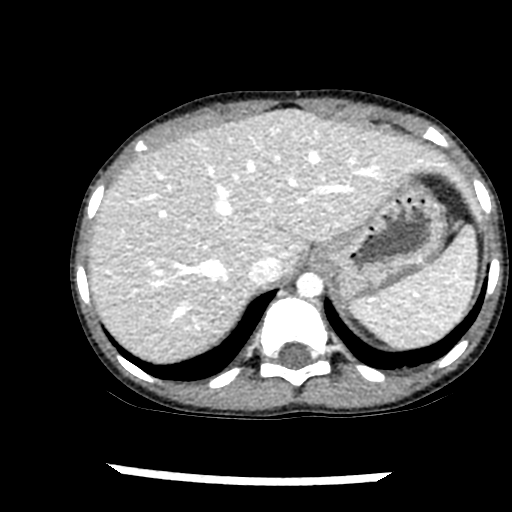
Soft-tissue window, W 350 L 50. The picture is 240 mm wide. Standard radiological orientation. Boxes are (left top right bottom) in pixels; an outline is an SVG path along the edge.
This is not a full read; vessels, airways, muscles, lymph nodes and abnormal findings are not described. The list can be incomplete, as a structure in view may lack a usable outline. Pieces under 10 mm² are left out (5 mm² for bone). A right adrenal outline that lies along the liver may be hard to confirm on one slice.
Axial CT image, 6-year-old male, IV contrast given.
Anatomy:
The liver is at outline M284 108L402 134L435 146L452 159L464 176L479 205L481 221H477L471 208L446 177L436 172L419 173L402 182L362 226L346 235L320 241L297 267H291L274 255L257 260L247 274L258 289L245 302L229 328L208 347L170 362L152 361L128 350L113 337L98 315L89 277L92 228L110 185L135 155L153 145L231 119Z. Right lung at outline M268 293H272V297L261 312L245 342L226 365L210 375L198 379L160 377L144 370L123 354V352L127 353L140 362L151 366H173L203 356L221 346L240 325L252 303Z. Vertebral canal: (275 342 314 369). The esophagus is at outline M331 239L339 240L330 249L328 254L331 271L328 273H323L312 270L305 263L306 257L319 243Z. Left lung at outline M326 303L333 309L340 322L360 342L372 350L386 354L415 352L441 342L468 317L477 304L479 305L478 311L469 326L438 357L428 361H421L415 365H409L402 361V365H396L394 367H375L357 357L336 332L326 313Z. The stomach is at outline M409 179L423 184L445 209L446 228L441 245L412 271L381 287L342 300L334 278L331 251L364 227Z. The spleen is at outline M466 224H470L475 233L477 266L465 313L448 332L425 345L397 349L357 320L347 306L349 301L387 288L421 270L448 248Z. The bone is at (77 267 89 302); (88 186 103 217); outline M118 356L139 368L148 375L152 379V381L139 378L130 373L119 362Z; (136 141 145 151); (210 368 238 388); outline M288 297L303 300L317 310L326 332V349L323 353L313 356V349L309 345L296 340L283 343L276 350L275 356L273 354L267 355L263 351L260 340L267 312L278 300Z; outline M318 361H326L330 367L329 371L327 373L319 375H311L298 385L293 384L279 375L263 376L260 372L261 366L264 363L276 364L288 369L298 370Z; (357 365 384 381); (424 127 447 146); (439 341 467 367); (474 180 491 212); (488 259 499 293). The body surface (skin) is at outline M304 89L357 90L413 106L451 130L478 161L495 190L510 236L507 241L510 291L489 341L476 360L446 386L399 409L376 415L322 417L289 414L265 419L203 417L181 413L143 397L121 382L98 356L81 325L72 296V239L80 206L91 181L129 136L182 104L230 91Z.